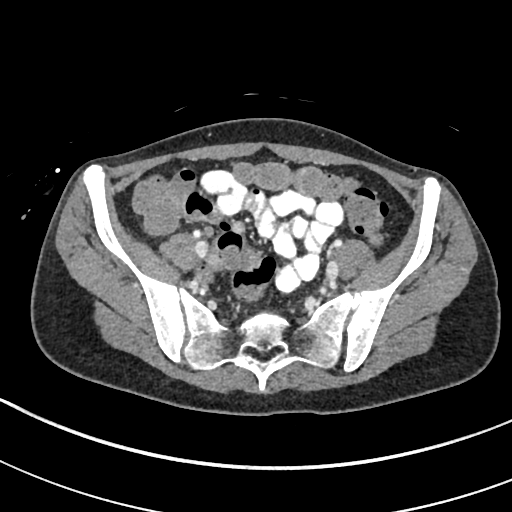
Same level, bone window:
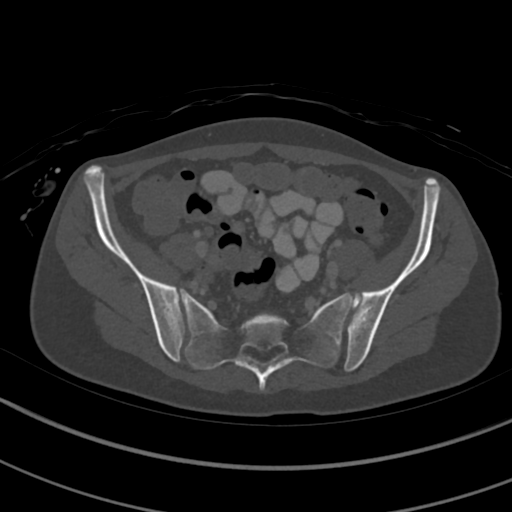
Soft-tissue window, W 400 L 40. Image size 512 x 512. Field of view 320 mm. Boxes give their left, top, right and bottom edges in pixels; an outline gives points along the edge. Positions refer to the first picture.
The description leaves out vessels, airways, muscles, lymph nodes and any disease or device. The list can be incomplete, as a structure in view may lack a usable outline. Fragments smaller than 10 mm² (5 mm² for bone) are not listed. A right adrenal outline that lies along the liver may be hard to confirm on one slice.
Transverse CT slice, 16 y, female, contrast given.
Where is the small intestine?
Outline (210, 170) (228, 170) (240, 184) (257, 187) (268, 195) (291, 189) (322, 202) (340, 204) (344, 220) (324, 242) (317, 272) (310, 280) (301, 282) (288, 293) (275, 286) (284, 258) (274, 250) (269, 238) (257, 233) (254, 217) (249, 211) (222, 217) (213, 224) (203, 220) (186, 223) (182, 219) (184, 199) (202, 175); left=233, top=220, right=245, bottom=232; 33.8 cm².
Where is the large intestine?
Outline (184, 166) (188, 166) (195, 171) (197, 180) (183, 199) (182, 213) (176, 227) (164, 235) (148, 235) (144, 230) (144, 217) (135, 213) (132, 209) (132, 193) (135, 184) (155, 173) (160, 173) (167, 180); outline (226, 219) (235, 231) (245, 236) (251, 246) (270, 253) (277, 260) (277, 270) (273, 279) (264, 295) (255, 301) (238, 300) (232, 291) (230, 276) (225, 272) (216, 271) (216, 279) (209, 284) (200, 282) (196, 277) (196, 267) (219, 233) (218, 222); outline (239, 160) (252, 165) (266, 161) (281, 162) (287, 164) (292, 172) (302, 166) (311, 165) (325, 173) (355, 178) (377, 192) (390, 205) (390, 214) (382, 227) (385, 243) (375, 247) (363, 235) (355, 234) (351, 230) (341, 197) (324, 201) (298, 192) (291, 184) (279, 191) (270, 191) (255, 184) (240, 182) (232, 174) (233, 166); 46.3 cm².
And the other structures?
Bones: outline (92, 165) (102, 169) (111, 228) (132, 263) (144, 275) (173, 285) (178, 292) (183, 288) (226, 329) (240, 327) (260, 314) (307, 324) (320, 306) (346, 292) (353, 296) (389, 285) (401, 273) (414, 251) (426, 179) (434, 178) (440, 191) (430, 249) (424, 260) (390, 296) (363, 361) (350, 371) (344, 368) (347, 327) (356, 311) (351, 307) (343, 321) (337, 357) (330, 366) (311, 365) (295, 359) (273, 371) (261, 390) (257, 376) (233, 361) (225, 361) (210, 369) (194, 369) (189, 364) (190, 357) (185, 348) (192, 335) (180, 299) (184, 332) (179, 361) (174, 361) (163, 351) (140, 281) (131, 268) (106, 247) (97, 232) (84, 182) (84, 172) with a hole (278, 344) (284, 347) (283, 351) (267, 365) (237, 354) (250, 345) (265, 355)
Skin surface: outline (240, 118) (289, 118) (316, 124) (400, 162) (436, 172) (453, 185) (489, 249) (501, 308) (501, 328) (495, 352) (476, 375) (443, 391) (354, 413) (299, 415) (286, 412) (265, 417) (240, 417) (179, 409) (97, 385) (71, 375) (44, 354) (32, 330) (30, 296) (44, 236) (58, 195) (70, 177) (96, 158) (127, 152) (208, 124)